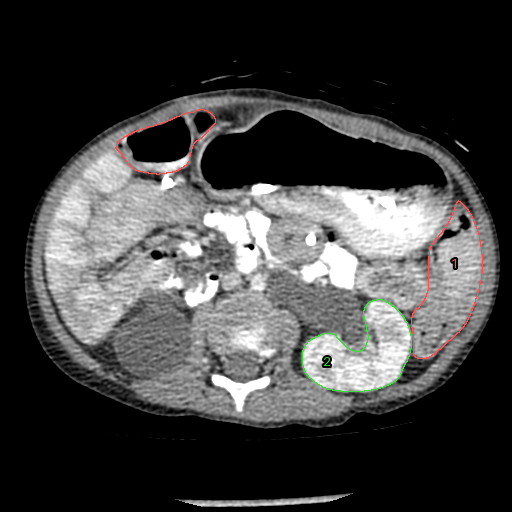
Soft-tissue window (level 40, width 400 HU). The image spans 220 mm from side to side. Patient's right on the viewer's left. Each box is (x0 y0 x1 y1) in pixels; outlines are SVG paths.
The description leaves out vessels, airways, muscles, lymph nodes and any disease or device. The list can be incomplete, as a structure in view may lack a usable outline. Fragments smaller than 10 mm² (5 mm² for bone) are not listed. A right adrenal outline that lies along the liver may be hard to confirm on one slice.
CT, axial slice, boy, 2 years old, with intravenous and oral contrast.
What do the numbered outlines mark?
1: large intestine
2: left kidney
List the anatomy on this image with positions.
[{"structure": "spinal canal", "location": ["(220 348 262 382)"]},
{"structure": "stomach", "location": ["outline M278 107L296 108L347 132L422 150L434 156L446 169L452 184L451 209L437 234L411 255L379 257L352 247L334 228L323 223L273 213L250 196L230 199L206 190L198 177L197 160L207 140L218 131L242 128L265 111Z"]},
{"structure": "small intestine", "location": ["outline M107 148H113L135 173L187 175L212 204L229 212L235 214L258 208L274 218L294 217L333 230L351 249L363 256L392 261L422 260L426 265L423 297L412 309L404 311L383 297H369L332 285L326 275L306 283L289 270L272 266L243 274L236 269L232 247L225 238L200 225L176 224L156 230L117 257L107 268V273H114L162 240L185 238L197 242L202 247V255L199 259L180 261L175 266L176 271L187 280L197 282L208 269H218L223 275L215 295L192 308L184 306L170 291L146 295L136 302L131 312L103 341L88 347L75 337L52 301L46 282L44 244L48 224L60 198L84 168Z"]},
{"structure": "large intestine", "location": ["outline M198 109L210 112L215 118V123L193 144L187 164L176 171L156 174L135 170L115 148L121 138L136 130Z", "outline M458 200L468 209L479 234L482 254L479 289L471 313L459 332L431 356L417 358L413 354L412 313L428 289L430 246L445 227Z"]},
{"structure": "right kidney", "location": ["outline M168 293L189 318L193 339L191 355L185 364L171 373L157 377L132 375L116 361L110 338L118 325L144 299Z"]},
{"structure": "left kidney", "location": ["outline M376 299L394 306L409 327L411 348L399 377L383 387L364 391L332 390L314 382L302 365V350L307 341L323 333H332L348 348L361 350L368 338L363 310L368 302Z"]},
{"structure": "skeleton", "location": ["outline M213 375L223 376L233 382L243 384L267 376L269 378V382L262 388H257L248 392L243 399V404L241 410L239 411L236 408V403L231 393L226 388L216 385L212 381Z", "(233 328 273 356)"]},
{"structure": "outer skin contour", "location": ["outline M233 86L266 88L386 118L445 148L477 185L490 212L498 240L497 292L489 318L476 343L454 373L429 394L399 409L359 416L331 427L260 429L135 409L75 381L43 349L28 312L24 260L32 215L48 183L75 152L111 126L181 96Z"]}]